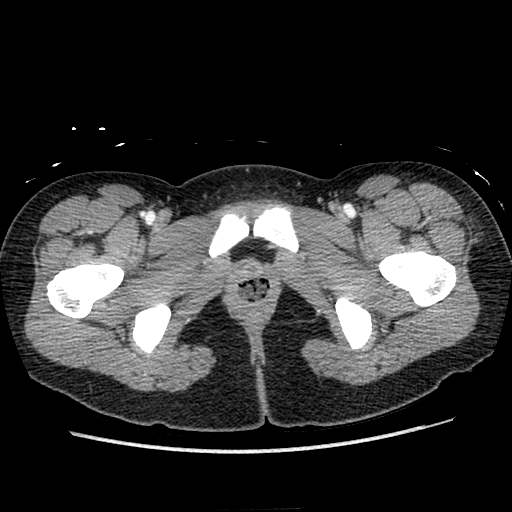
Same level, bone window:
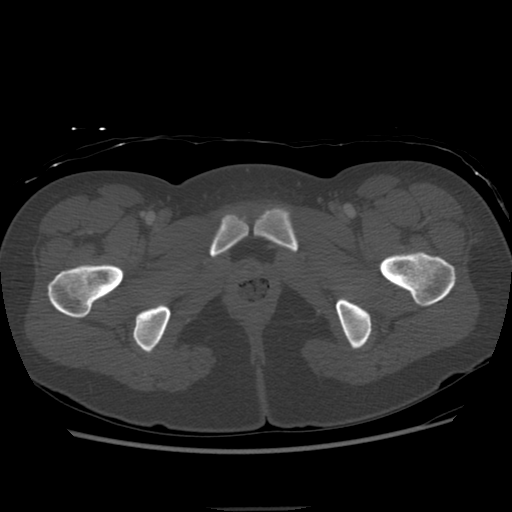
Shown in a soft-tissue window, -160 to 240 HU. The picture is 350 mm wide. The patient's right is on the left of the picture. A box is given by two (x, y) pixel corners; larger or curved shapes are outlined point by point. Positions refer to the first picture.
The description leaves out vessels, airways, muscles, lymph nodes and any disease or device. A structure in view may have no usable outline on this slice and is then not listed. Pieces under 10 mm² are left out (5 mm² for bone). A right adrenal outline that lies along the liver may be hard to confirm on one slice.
Pediatric CT, axial slice, 15 y, girl, IV contrast given.
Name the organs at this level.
Rectum, uterus and cervix, right proximal femur and left proximal femur.
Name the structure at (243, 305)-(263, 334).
Rectum.
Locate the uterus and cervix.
At (235, 276)-(271, 304).
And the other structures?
Right proximal femur: outline (86, 265) (115, 266) (121, 270) (122, 278) (114, 288) (96, 298) (84, 316) (71, 316) (53, 305) (48, 294) (48, 286) (60, 272)
Left proximal femur: outline (418, 252) (440, 257) (450, 264) (454, 271) (454, 283) (449, 292) (440, 299) (423, 306) (414, 300) (407, 289) (388, 280) (380, 270) (380, 263) (386, 257)
Other bones: (132, 303)-(170, 353); outline (226, 214) (235, 214) (240, 219) (245, 217) (244, 221) (248, 226) (248, 233) (246, 236) (227, 250) (218, 254) (215, 257) (212, 257) (209, 254) (209, 248) (213, 237) (220, 226) (221, 219); (253, 207)-(298, 252); (335, 297)-(372, 349)
Outer skin contour: outline (398, 161) (432, 164) (468, 183) (492, 212) (511, 253) (510, 295) (492, 350) (474, 368) (449, 378) (427, 397) (387, 415) (344, 427) (263, 425) (248, 431) (204, 433) (133, 425) (101, 415) (44, 387) (29, 373) (1, 295) (0, 246) (20, 209) (48, 184) (73, 174) (98, 171) (133, 172) (179, 183) (211, 170) (241, 164) (280, 166) (327, 178) (361, 164)